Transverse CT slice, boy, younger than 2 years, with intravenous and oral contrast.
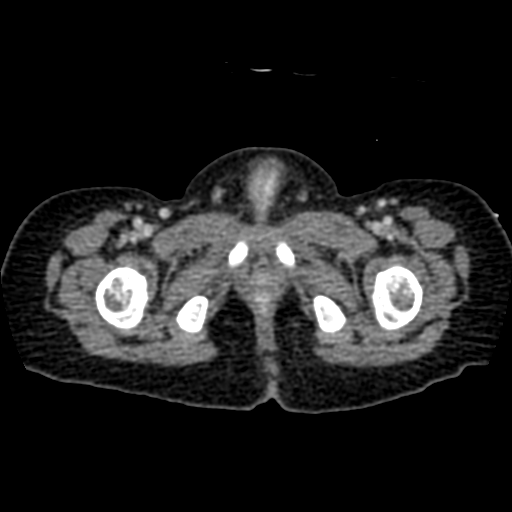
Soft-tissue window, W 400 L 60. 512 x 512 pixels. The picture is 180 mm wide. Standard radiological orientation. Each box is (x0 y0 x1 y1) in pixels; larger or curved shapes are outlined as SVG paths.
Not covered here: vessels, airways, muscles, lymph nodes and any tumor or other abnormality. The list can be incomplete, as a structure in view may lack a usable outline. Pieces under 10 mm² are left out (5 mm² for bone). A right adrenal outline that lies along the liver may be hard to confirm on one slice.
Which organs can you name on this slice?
Right proximal femur, rectum and left proximal femur.
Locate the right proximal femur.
Outline M117 267H130L143 274L149 292V298L140 319L127 328H119L107 322L99 313L96 305L95 294L98 284L111 270Z.
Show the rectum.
At (248 291 272 322).
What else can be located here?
- Left proximal femur: outline M396 265L407 268L414 274L421 288L422 298L419 309L411 321L394 329H386L379 324L376 318L371 294L376 274L380 270Z
- Other bones: outline M195 296L204 297L207 300V307L201 328L196 332H189L180 327L176 318L184 305Z; (229 242 247 265); (276 242 294 265); outline M317 296H324L328 298L339 308L345 318L343 325L339 329L333 332H327L320 327L314 308V299Z
- Skin surface: outline M259 146L285 148L310 158L331 176L339 193L344 196L356 195L364 189L403 178L447 180L478 194L510 228L511 240L507 299L510 308L488 354L471 368L411 395L366 408L327 413L291 411L282 408L272 398L256 407L237 410L189 406L58 381L42 375L26 362L1 309V303H4L1 266L11 237L34 208L62 192L92 186H127L151 192L163 201L178 199L187 183L215 159L235 150Z